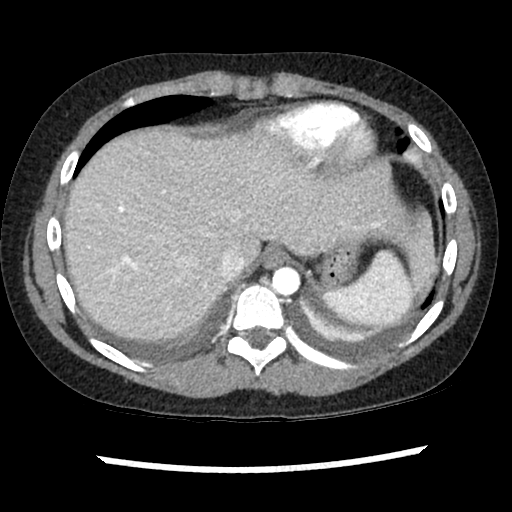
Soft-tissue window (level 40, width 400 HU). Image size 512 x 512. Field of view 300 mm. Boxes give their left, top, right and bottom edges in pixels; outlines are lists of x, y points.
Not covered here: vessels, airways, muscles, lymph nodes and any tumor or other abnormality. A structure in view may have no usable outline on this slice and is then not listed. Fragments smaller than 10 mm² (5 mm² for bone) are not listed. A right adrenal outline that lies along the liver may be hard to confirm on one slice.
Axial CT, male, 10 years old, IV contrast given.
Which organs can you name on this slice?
Spinal canal, right lung, left lung, heart, esophagus, liver, spleen and stomach.
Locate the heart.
Outline (314, 98) (343, 100) (369, 118) (375, 127) (377, 148) (368, 163) (343, 173) (320, 171) (301, 163) (238, 120) (250, 107).
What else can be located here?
Spinal canal: left=245, top=325, right=270, bottom=347
Right lung: outline (164, 96) (197, 96) (207, 99) (208, 102) (199, 109) (178, 115) (167, 121) (152, 125) (142, 125) (123, 131) (107, 140) (81, 167) (77, 167) (86, 146) (107, 122) (129, 108)
Left lung: left=398, top=140, right=406, bottom=149
Esophagus: left=261, top=244, right=285, bottom=269
Liver: outline (160, 130) (198, 139) (225, 137) (247, 130) (261, 136) (306, 168) (334, 176) (359, 170) (378, 158) (385, 159) (392, 167) (393, 180) (405, 208) (411, 213) (421, 204) (430, 215) (435, 260) (426, 283) (417, 292) (404, 253) (384, 237) (369, 235) (359, 243) (335, 243) (309, 256) (297, 256) (279, 241) (264, 240) (258, 256) (233, 280) (196, 328) (185, 337) (165, 344) (145, 344) (126, 341) (104, 331) (81, 309) (69, 280) (63, 248) (66, 200) (77, 175) (105, 144) (131, 132)
Spleen: outline (380, 249) (392, 250) (407, 273) (414, 290) (414, 301) (410, 309) (399, 319) (379, 325) (353, 323) (330, 311) (322, 299) (323, 294) (353, 283)
Stomach: left=315, top=244, right=361, bottom=286
Skeleton: left=47, top=218, right=61, bottom=249; outline (58, 274) (66, 280) (71, 288) (74, 296) (73, 311) (68, 307) (60, 293) (56, 280); outline (73, 152) (77, 154) (77, 161) (75, 167) (71, 177) (66, 182) (62, 183) (60, 180) (62, 166) (67, 157); outline (93, 339) (116, 349) (143, 370) (135, 370) (126, 367) (104, 355) (95, 348) (91, 341); outline (234, 337) (240, 337) (245, 340) (252, 349) (260, 351) (265, 349) (269, 343) (276, 337) (281, 337) (285, 341) (285, 347) (281, 352) (264, 364) (260, 369) (259, 373) (257, 374) (255, 372) (254, 366) (247, 359) (239, 354) (233, 353) (228, 350) (228, 343); left=234, top=286, right=283, bottom=329; outline (288, 327) (303, 343) (309, 347) (348, 366) (345, 368) (332, 368) (309, 360) (298, 351) (288, 338) (286, 333); outline (411, 124) (422, 131) (426, 136) (430, 145) (429, 151) (422, 149) (412, 138) (409, 131) (409, 126); outline (439, 301) (442, 303) (442, 306) (435, 319) (420, 335) (412, 341) (409, 341) (422, 318); left=442, top=183, right=456, bottom=212; left=443, top=240, right=456, bottom=273
Outer skin contour: outline (166, 52) (352, 54) (404, 72) (449, 105) (471, 136) (485, 166) (497, 213) (498, 250) (493, 286) (483, 321) (466, 356) (447, 379) (409, 401) (335, 417) (239, 421) (201, 417) (176, 419) (106, 405) (84, 397) (60, 381) (37, 358) (24, 339) (1, 287) (1, 213) (20, 157) (44, 113) (77, 81) (121, 60)